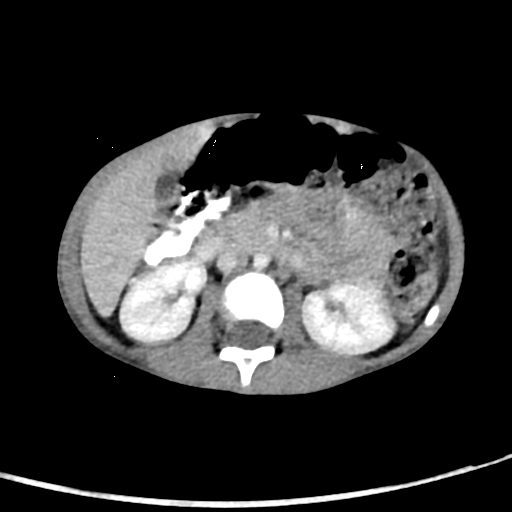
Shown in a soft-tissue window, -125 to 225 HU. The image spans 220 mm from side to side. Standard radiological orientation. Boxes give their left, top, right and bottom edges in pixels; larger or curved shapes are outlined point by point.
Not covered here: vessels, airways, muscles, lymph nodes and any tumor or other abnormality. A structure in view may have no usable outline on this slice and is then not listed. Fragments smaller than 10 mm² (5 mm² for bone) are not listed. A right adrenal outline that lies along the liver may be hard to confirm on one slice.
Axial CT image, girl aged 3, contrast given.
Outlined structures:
Liver at outline (200, 130) (206, 130) (207, 134) (189, 164) (179, 170) (163, 169) (154, 176) (150, 198) (156, 214) (149, 237) (121, 288) (115, 306) (107, 316) (103, 316) (90, 299) (82, 273) (82, 242) (92, 207) (111, 180) (131, 162) (166, 142). Right kidney: outline (182, 257) (201, 260) (206, 271) (205, 283) (195, 295) (188, 324) (166, 343) (149, 345) (132, 339) (120, 323) (120, 309) (128, 289) (137, 278) (152, 268). Large intestine: outline (262, 111) (301, 113) (346, 133) (367, 130) (383, 134) (406, 149) (413, 170) (427, 175) (440, 226) (435, 255) (437, 285) (432, 298) (414, 321) (402, 322) (399, 319) (384, 274) (385, 259) (394, 246) (394, 239) (376, 214) (339, 187) (314, 193) (268, 182) (244, 185) (235, 191) (225, 214) (203, 229) (185, 254) (156, 263) (127, 284) (148, 245) (160, 212) (178, 194) (179, 173) (192, 163) (208, 135) (218, 126). Gallbladder: left=152, top=170, right=177, bottom=204. Duodenum: outline (208, 229) (216, 230) (232, 241) (248, 246) (261, 246) (273, 243) (292, 245) (303, 254) (305, 262) (300, 268) (291, 268) (266, 252) (254, 251) (244, 254) (232, 250) (222, 251) (210, 260) (201, 259) (194, 254) (194, 245) (201, 233). Pancreas: left=216, top=211, right=270, bottom=244. The spinal canal is at left=231, top=322, right=265, bottom=349. Small intestine: outline (255, 184) (269, 184) (314, 195) (339, 189) (376, 216) (393, 242) (383, 258) (384, 285) (381, 287) (365, 277) (353, 275) (338, 277) (322, 285) (303, 277) (299, 270) (305, 266) (306, 256) (292, 242) (290, 229) (259, 211) (234, 209) (236, 192). Left kidney at outline (348, 277) (368, 280) (380, 288) (388, 298) (395, 316) (396, 326) (391, 338) (383, 345) (363, 353) (339, 353) (322, 347) (309, 335) (302, 320) (302, 304) (310, 293). Skeleton at outline (265, 346) (271, 346) (273, 348) (273, 356) (270, 359) (261, 361) (257, 364) (252, 372) (249, 382) (246, 385) (242, 383) (240, 371) (236, 363) (233, 361) (221, 359) (219, 356) (221, 351) (226, 347) (237, 347) (243, 350) (255, 350); left=224, top=274, right=283, bottom=327; left=425, top=306, right=438, bottom=325. Outer skin contour at outline (262, 110) (308, 111) (348, 118) (370, 130) (401, 138) (435, 159) (457, 198) (465, 238) (461, 284) (443, 324) (420, 348) (387, 367) (328, 389) (297, 395) (246, 395) (181, 385) (129, 366) (97, 349) (70, 319) (57, 280) (62, 231) (84, 185) (115, 156) (172, 128) (195, 121) (216, 120) (227, 114) (261, 113).